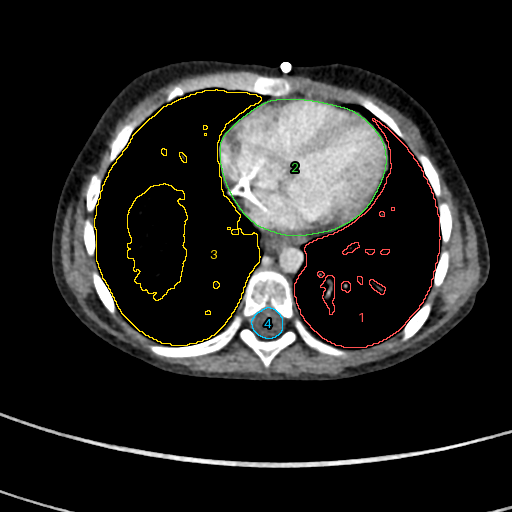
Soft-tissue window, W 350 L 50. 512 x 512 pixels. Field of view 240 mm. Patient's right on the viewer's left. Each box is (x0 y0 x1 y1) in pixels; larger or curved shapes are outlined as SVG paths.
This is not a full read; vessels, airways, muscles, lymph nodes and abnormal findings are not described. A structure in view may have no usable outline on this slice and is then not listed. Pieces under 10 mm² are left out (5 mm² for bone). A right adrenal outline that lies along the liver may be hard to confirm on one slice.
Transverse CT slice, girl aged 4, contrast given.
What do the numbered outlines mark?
1: left lung
2: heart
3: right lung
4: spinal canal
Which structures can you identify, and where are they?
| Organ or tissue | Where |
|---|---|
| Spinal canal | outline M266 307L275 309L282 317V330L278 335L272 338H265L258 335L253 330L251 324V320L254 315Z |
| Right lung | outline M215 89L247 92L261 97L258 103L225 125L217 143L223 194L240 214L237 227L244 234H257L260 257L247 278L237 306L214 335L196 343L171 345L139 331L118 308L96 261V205L112 165L132 135L149 118L180 98Z with a hole M164 183L184 194V198L177 201L187 216L182 245L186 255L180 280L156 300L153 297L155 292L143 290L134 280L140 271L133 269L134 260L127 256V244L131 242L127 215L138 196L151 186Z; 53.8 cm² |
| Left lung | outline M372 118L387 127L407 147L427 179L439 216V253L431 286L423 302L398 331L366 347H343L322 338L304 320L294 296V283L306 265L305 245L353 222L371 206L386 182L391 167L390 150L384 134Z with a hole M328 275L334 278V310L331 314L322 297L325 288L320 286Z with a hole M371 279L385 288L382 294L371 286Z; 38.6 cm² |
| Heart | outline M276 99L312 100L347 108L364 118L380 136L386 155L383 177L367 207L349 222L328 231L285 235L256 225L233 199L222 173L220 142L239 119L257 106Z; 39.6 cm² |
| Esophagus | (267 236 283 251) |
| Bones | (84 223 94 253); (87 176 99 210); (94 275 113 311); (110 126 131 159); outline M236 320H238V325L230 338L225 344L213 351L195 356L175 357L159 354L152 349L154 347H187L206 342L224 333Z; (168 89 181 98); outline M246 329L249 330L259 342H274L280 339L287 332H291L294 335V339L290 343L281 348L266 365L254 349L242 338L241 333L243 330Z; outline M260 272H273L279 274L286 281L291 301V315L289 317L281 314L273 306L270 308L263 306L251 315L245 314L246 297L250 281L253 276Z; outline M259 78H267L272 80L284 79L289 83V89L282 95H276L272 92L261 93L254 89V84Z; outline M297 323H299L313 339L340 353H326L310 345L300 332Z; outline M366 102L371 103L386 114L394 122L401 134H398L386 122L373 113L365 105Z; (405 306 429 337); (421 157 440 194); (435 253 447 285); (440 204 451 241) |
| Skin surface | outline M197 59L268 65L348 64L377 73L412 96L429 114L446 142L471 192L485 232L489 254L487 276L463 319L436 342L399 363L362 375L322 381H253L181 375L155 367L118 349L84 325L60 293L52 268L55 215L68 173L106 108L128 83L153 68Z |